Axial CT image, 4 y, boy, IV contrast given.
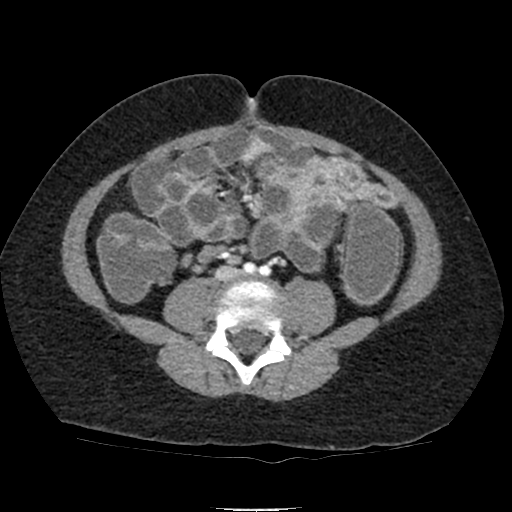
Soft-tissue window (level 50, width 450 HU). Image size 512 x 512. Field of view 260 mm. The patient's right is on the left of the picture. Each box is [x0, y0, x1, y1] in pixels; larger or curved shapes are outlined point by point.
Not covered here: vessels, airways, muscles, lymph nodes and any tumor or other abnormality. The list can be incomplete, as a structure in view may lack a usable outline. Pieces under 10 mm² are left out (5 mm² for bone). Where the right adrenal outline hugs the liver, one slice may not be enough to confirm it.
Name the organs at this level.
Large intestine and small intestine.
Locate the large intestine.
Outline 115,211 126,211 155,223 173,246 176,255 171,273 164,280 152,283 144,297 134,304 123,304 110,294 98,266 96,240 107,217; outline 359,205 372,205 382,210 397,225 403,239 403,256 397,278 389,291 371,305 356,303 347,294 343,284 348,221 352,210.
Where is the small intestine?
Outline 260,125 310,146 320,156 339,156 354,162 371,180 394,194 397,206 386,208 360,202 345,211 341,215 339,233 325,248 325,264 314,273 303,272 281,251 263,258 255,257 245,238 218,241 198,238 182,247 174,245 159,222 136,204 129,184 132,170 152,158 172,159 188,150 205,146 230,130 250,130; outline 206,244 214,246 223,244 227,247 227,249 215,255 200,273 194,272 189,266 183,268 180,267 180,258 185,252 190,251 192,253 192,260 190,263 192,265 196,261 198,253.
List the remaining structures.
- Bones: outline 243,286 263,288 276,296 277,317 280,322 279,333 290,349 289,354 285,355 281,361 260,367 248,384 242,381 236,369 226,359 214,355 206,348 216,331 219,310 224,309 223,297 with a hole 240,320 253,327 272,329 275,334 269,349 250,366 243,365 226,347 228,343 224,330
- Skin surface: outline 192,74 220,74 249,87 285,75 315,76 351,86 385,104 407,121 444,165 487,246 499,282 503,308 495,343 479,378 460,408 442,427 403,447 355,451 315,451 270,445 181,446 85,429 62,419 46,401 22,358 1,300 1,244 49,168 90,123 144,88